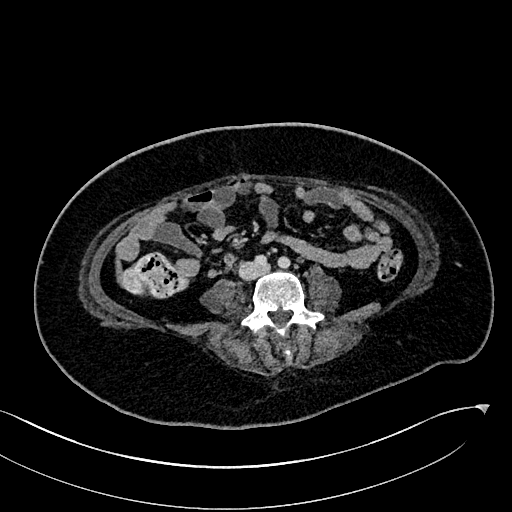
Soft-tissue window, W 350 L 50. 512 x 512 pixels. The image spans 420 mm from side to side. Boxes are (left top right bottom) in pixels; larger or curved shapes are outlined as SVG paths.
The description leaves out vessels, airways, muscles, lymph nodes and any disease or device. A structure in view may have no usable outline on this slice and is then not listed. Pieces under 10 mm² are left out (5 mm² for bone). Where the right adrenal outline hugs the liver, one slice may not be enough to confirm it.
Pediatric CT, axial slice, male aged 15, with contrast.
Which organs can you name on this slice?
Liver, small intestine and large intestine.
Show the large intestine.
Outline M153 251L164 255L181 275L189 279L184 289L164 298H153L130 292L120 285L123 278V271L143 255Z; outline M395 248H399L403 255L397 274L390 281H381L377 276L378 260L381 254Z; 19.2 cm².
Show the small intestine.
Outline M242 178L262 182L274 189L269 196L279 205L277 227L282 232L335 253L373 243L369 239L352 242L345 237L343 229L347 225L362 221L345 205L339 209L321 202L308 205L295 193L297 186L305 191L327 186L367 204L378 219L390 226L393 245L365 269L349 265H322L275 240L262 244L260 240L267 223L257 207L261 195L238 192L233 204L223 210L225 225H232L236 230L221 240L213 237L214 229L203 224L196 212L177 207L166 214L165 219L179 225L182 233L202 252L196 275H183L173 265L178 258H191L190 254L158 241L141 239L139 253L131 261L121 259L116 253L115 245L156 206L210 188L232 185Z; (207 268 217 277); (223 252 237 263); outline M307 209L315 212V216L310 223H306L302 219V214Z; 69.6 cm².
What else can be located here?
- Liver: outline M115 256H117L121 263L120 282H118L115 275Z; 1.1 cm²
- Bones: outline M276 272L291 274L296 277L304 296V307L309 312H317L323 316L314 323L315 327L296 322L289 324L294 313L291 309H284L282 307L267 312V316L273 325L265 324L254 330L248 325L242 324V321L254 311L253 296L256 283L260 278Z
- Skin surface: outline M270 122L321 124L366 136L411 156L442 180L473 221L489 261L493 281V318L485 343L476 355L466 361L438 365L309 419L283 425L249 429L162 425L118 411L93 397L70 380L53 361L36 326V268L58 215L92 177L136 150L198 130Z